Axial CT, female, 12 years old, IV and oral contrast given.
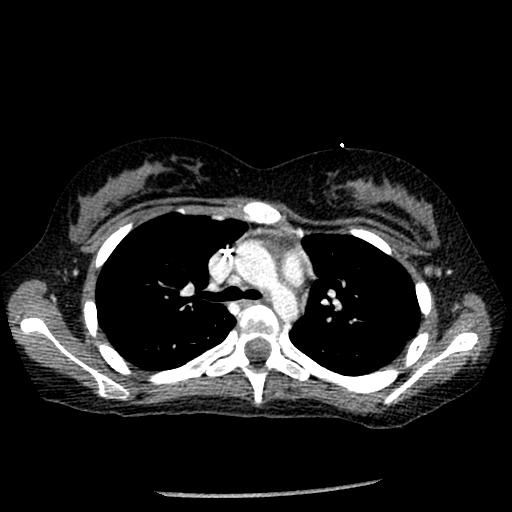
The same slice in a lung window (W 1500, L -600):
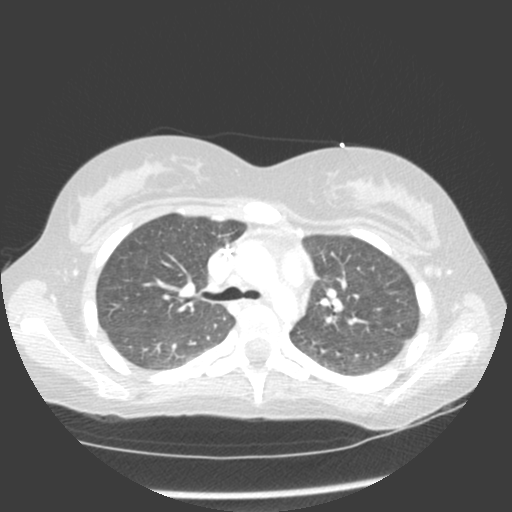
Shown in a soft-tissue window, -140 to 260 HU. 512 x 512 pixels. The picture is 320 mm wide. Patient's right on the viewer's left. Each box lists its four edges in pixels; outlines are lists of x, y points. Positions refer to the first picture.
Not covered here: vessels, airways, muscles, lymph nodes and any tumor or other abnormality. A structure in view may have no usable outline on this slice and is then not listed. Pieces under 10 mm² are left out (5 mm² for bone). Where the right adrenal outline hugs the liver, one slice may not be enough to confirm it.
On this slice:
- Right breast: outline (172, 154) (189, 156) (203, 163) (203, 172) (197, 182) (176, 192) (143, 194) (128, 199) (102, 216) (80, 243) (72, 244) (69, 241) (68, 217) (79, 192) (124, 166)
- Right lung: outline (172, 213) (204, 216) (216, 222) (236, 220) (245, 225) (236, 239) (227, 241) (209, 256) (207, 282) (199, 290) (189, 277) (181, 287) (156, 280) (160, 287) (176, 292) (180, 301) (186, 300) (177, 309) (179, 312) (187, 307) (192, 312) (194, 299) (203, 292) (222, 293) (224, 299) (206, 301) (220, 304) (235, 322) (218, 343) (189, 355) (177, 365) (152, 369) (128, 360) (102, 328) (98, 320) (96, 285) (104, 265) (131, 232) (155, 218)
- Esophagus: left=239, top=300, right=257, bottom=307
- Thymus: outline (260, 229) (285, 230) (294, 236) (297, 242) (288, 248) (280, 257) (278, 257) (263, 241) (245, 240) (241, 238) (250, 232)
- Spinal canal: left=244, top=337, right=272, bottom=366
- Left lung: outline (316, 234) (351, 236) (370, 244) (396, 262) (413, 285) (419, 311) (415, 332) (403, 342) (393, 358) (375, 369) (356, 374) (340, 373) (299, 349) (290, 338) (291, 330) (306, 313) (310, 291) (320, 278) (304, 246) (304, 240) with a hole (338, 277) (345, 278) (345, 288) (341, 287) with a hole (328, 287) (335, 289) (344, 306) (340, 312) (336, 313) (331, 307) (324, 307) (318, 302) with a hole (330, 314) (336, 315) (337, 319) (327, 324) (325, 317) with a hole (351, 317) (363, 321) (350, 325) (347, 320)
- Left breast: outline (356, 169) (369, 169) (378, 181) (409, 190) (430, 203) (435, 209) (440, 248) (434, 251) (424, 248) (404, 229) (382, 216) (330, 206) (322, 194) (324, 178) (334, 172)
- Skeleton: outline (30, 317) (39, 318) (45, 324) (50, 333) (59, 344) (75, 358) (88, 367) (120, 385) (127, 393) (120, 389) (113, 388) (110, 384) (103, 380) (102, 382) (105, 390) (104, 393) (106, 395) (101, 395) (99, 393) (99, 387) (96, 379) (86, 369) (63, 353) (47, 336) (36, 331) (25, 333) (21, 329) (21, 321); left=84, top=301, right=97, bottom=336; outline (128, 224) (130, 224) (131, 227) (127, 233) (114, 247) (106, 259) (100, 265) (96, 266) (96, 258) (103, 243) (114, 232); outline (101, 345) (106, 345) (113, 349) (123, 360) (129, 370) (129, 373) (124, 374) (114, 369) (101, 354) (99, 349); outline (258, 304) (270, 309) (276, 317) (279, 328) (277, 337) (280, 333) (286, 334) (296, 349) (323, 368) (348, 377) (391, 369) (397, 372) (395, 378) (381, 389) (367, 393) (351, 391) (311, 373) (301, 380) (274, 367) (269, 368) (266, 361) (271, 345) (262, 337) (254, 337) (244, 344) (244, 353) (248, 360) (246, 367) (254, 373) (265, 374) (258, 402) (254, 388) (240, 366) (220, 375) (209, 376) (203, 371) (196, 377) (170, 383) (151, 380) (154, 375) (181, 367) (221, 344) (234, 330) (239, 338) (239, 315); left=244, top=202, right=280, bottom=223; outline (354, 229) (365, 230) (375, 234) (388, 245) (390, 252) (387, 253) (365, 239) (354, 235) (351, 232); outline (465, 332) (474, 333) (477, 336) (477, 341) (470, 349) (465, 351) (456, 351) (442, 358) (394, 399) (387, 403) (385, 401) (390, 394) (403, 385) (418, 369) (442, 353) (456, 336); outline (423, 333) (426, 333) (428, 335) (425, 348) (421, 355) (412, 364) (406, 365) (406, 356) (410, 344) (415, 338); left=416, top=282, right=431, bottom=314
- Outer skin contour: outline (163, 136) (205, 142) (258, 167) (273, 166) (319, 150) (350, 147) (391, 154) (424, 173) (455, 208) (503, 301) (503, 318) (495, 344) (475, 384) (435, 411) (403, 427) (387, 430) (371, 429) (329, 417) (277, 419) (209, 413) (127, 417) (81, 411) (45, 397) (32, 379) (14, 339) (1, 297) (1, 275) (34, 247) (60, 194) (88, 163) (122, 144)